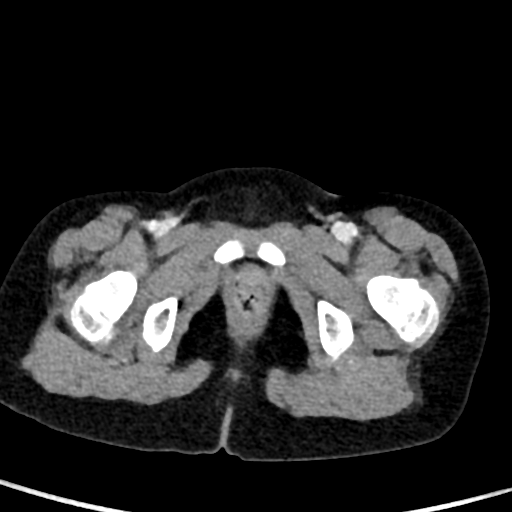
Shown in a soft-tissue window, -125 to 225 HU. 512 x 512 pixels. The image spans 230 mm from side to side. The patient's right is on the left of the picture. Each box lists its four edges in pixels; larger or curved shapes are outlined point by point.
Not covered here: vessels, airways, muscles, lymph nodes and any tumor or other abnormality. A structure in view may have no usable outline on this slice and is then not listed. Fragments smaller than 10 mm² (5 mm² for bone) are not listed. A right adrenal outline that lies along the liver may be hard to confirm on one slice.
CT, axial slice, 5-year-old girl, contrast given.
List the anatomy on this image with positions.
| Organ or tissue | Where |
|---|---|
| Rectum | outline (247, 283) (261, 287) (265, 296) (265, 308) (263, 312) (258, 316) (250, 319) (243, 317) (237, 311) (233, 303) (233, 294) (236, 287) (241, 284) |
| Right proximal femur | outline (119, 270) (133, 274) (137, 283) (135, 293) (127, 307) (114, 322) (113, 333) (107, 339) (103, 341) (86, 339) (72, 322) (72, 308) (88, 285) |
| Left proximal femur | outline (377, 276) (415, 279) (432, 296) (438, 309) (439, 321) (431, 336) (424, 343) (416, 345) (402, 339) (393, 326) (371, 305) (367, 294) (367, 285) (372, 278) |
| Other bones | outline (170, 297) (176, 299) (176, 312) (171, 336) (169, 341) (162, 348) (154, 351) (143, 337) (144, 318) (150, 306); left=214, top=241, right=242, bottom=263; left=258, top=243, right=285, bottom=265; outline (320, 301) (325, 301) (342, 311) (349, 318) (351, 324) (353, 338) (350, 344) (336, 358) (334, 358) (324, 349) (320, 340) (318, 320) (318, 303) |
| Skin surface | outline (248, 166) (287, 170) (335, 192) (384, 190) (416, 196) (440, 206) (467, 230) (487, 273) (490, 321) (467, 402) (446, 433) (428, 443) (386, 453) (318, 461) (261, 462) (222, 454) (186, 455) (115, 447) (56, 431) (1, 407) (1, 271) (41, 218) (59, 204) (83, 194) (113, 189) (164, 189) (213, 170) |